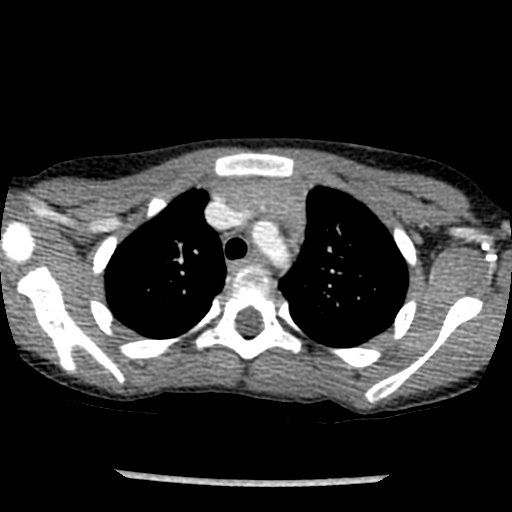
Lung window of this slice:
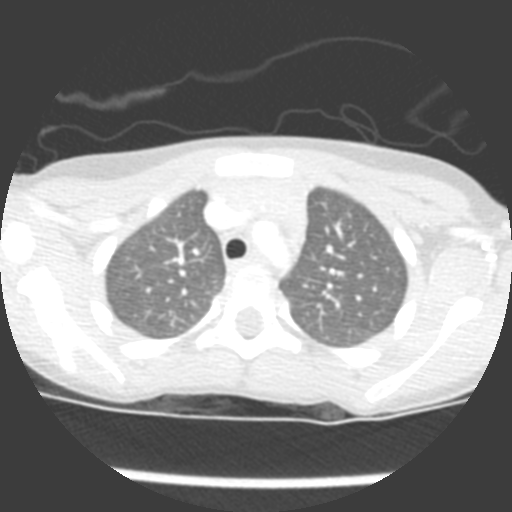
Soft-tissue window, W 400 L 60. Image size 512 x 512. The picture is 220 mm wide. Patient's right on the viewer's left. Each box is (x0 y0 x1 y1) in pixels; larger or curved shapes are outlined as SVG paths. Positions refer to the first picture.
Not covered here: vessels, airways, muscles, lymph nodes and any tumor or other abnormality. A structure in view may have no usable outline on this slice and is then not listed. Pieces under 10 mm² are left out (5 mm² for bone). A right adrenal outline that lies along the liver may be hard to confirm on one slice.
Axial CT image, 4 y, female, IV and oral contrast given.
Anatomy:
- Right lung: outline M190 190H202L207 195L203 218L216 233L223 250V284L203 316L186 331L173 337H149L122 322L113 312L106 294V269L117 248L128 237Z with a hole M176 239L183 243L184 263L181 265L173 261L178 253Z
- Thymus: outline M246 176L290 178L304 180L310 184L306 197L305 226L300 238L292 235L272 213L249 210L226 201L218 195L217 183L219 180Z
- Spinal canal: (237 310 261 336)
- Esophagus: (245 252 266 269)
- Left lung: outline M318 187L344 194L364 206L387 231L407 273L403 299L393 320L381 331L349 346L327 345L311 337L292 317L290 301L279 286L300 255L306 239L308 195Z
- Skeleton: (2 223 33 261); outline M41 267L47 269L57 284L66 314L74 322V325L115 365L122 375L123 381L120 382L107 367L78 343L72 344L69 351L74 368L68 370L61 364L53 339L38 322L33 302L17 288L22 278Z; (91 301 111 334); (93 237 116 272); (122 339 174 358); (148 199 164 215); outline M252 287L263 293V297L274 305L275 319L284 332L298 340L299 350L294 352L273 345L252 357H243L233 348L220 343L198 347L196 340L218 325L224 315L225 303L230 298L235 297L234 292L240 288Z with a hole M248 304L253 305L261 312L265 328L252 340L243 339L234 329L233 321L237 311Z; (200 299 220 325); (215 154 293 175); (278 302 293 325); (338 348 378 367); outline M465 297L479 300L482 303L481 309L473 317L461 322L437 349L393 391L383 397H378L377 399L370 401L367 398L366 393L374 385L408 368L429 350L438 338L439 332L450 308L458 300Z; (395 301 415 338); (396 232 415 263)
- Outer skin contour: outline M234 137L333 140L423 156L466 175L510 215V306L490 357L470 388L429 405L375 415H361L324 403H282L231 394H169L118 402L66 388L45 377L25 360L1 305L0 233L4 211L1 206L12 186L27 175L75 158Z